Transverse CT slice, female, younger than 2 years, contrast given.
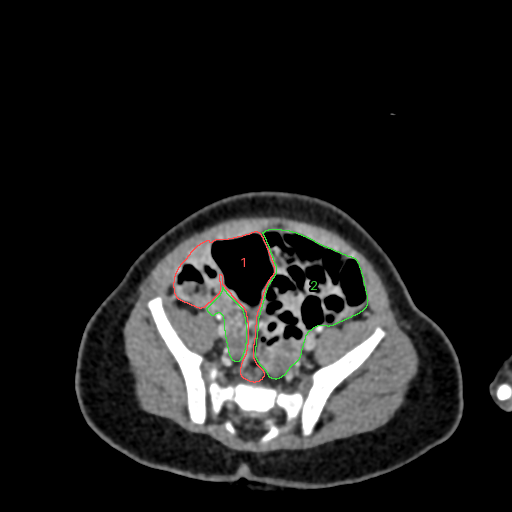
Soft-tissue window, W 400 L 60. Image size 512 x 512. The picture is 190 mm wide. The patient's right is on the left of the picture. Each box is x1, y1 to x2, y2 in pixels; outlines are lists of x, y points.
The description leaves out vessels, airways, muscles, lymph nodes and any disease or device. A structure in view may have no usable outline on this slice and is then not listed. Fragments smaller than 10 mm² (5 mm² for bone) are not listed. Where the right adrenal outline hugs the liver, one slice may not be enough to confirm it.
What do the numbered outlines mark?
1: large intestine
2: small intestine
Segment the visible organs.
| Organ or tissue | Where |
|---|---|
| Small intestine | outline [222, 287, 242, 308, 245, 317, 246, 343, 243, 355, 239, 361, 232, 360, 229, 355, 225, 337, 223, 316, 219, 312, 211, 315, 206, 309, 220, 294]; outline [268, 229, 296, 232, 355, 258, 368, 300, 359, 313, 333, 325, 318, 325, 310, 330, 305, 336, 299, 359, 276, 379, 268, 376, 255, 357, 258, 317, 267, 286, 276, 272, 262, 233] |
| Large intestine | outline [254, 231, 263, 237, 274, 266, 256, 316, 253, 357, 264, 376, 255, 382, 240, 374, 248, 343, 246, 312, 222, 284, 222, 276, 219, 275, 219, 293, 201, 308, 178, 299, 173, 287, 178, 267, 197, 245, 206, 240, 227, 239] |
| Bones | outline [157, 297, 161, 299, 163, 311, 181, 342, 188, 350, 201, 357, 199, 370, 205, 389, 205, 416, 201, 423, 194, 422, 191, 418, 186, 382, 182, 370, 159, 332, 148, 306, 148, 303]; outline [377, 328, 384, 333, 383, 336, 369, 355, 330, 392, 307, 434, 304, 433, 302, 423, 302, 405, 291, 418, 286, 409, 275, 400, 265, 411, 245, 410, 232, 398, 225, 399, 217, 411, 213, 408, 210, 392, 210, 386, 213, 383, 221, 389, 235, 388, 243, 384, 274, 390, 277, 396, 299, 394, 303, 404, 313, 385, 314, 374, 365, 341]; x1=226 y1=424 x2=233 y2=431; x1=263 y1=426 x2=278 y2=441; x1=498 y1=386 x2=510 y2=398 |
| Skin surface | outline [254, 190, 299, 192, 326, 200, 344, 210, 379, 243, 413, 298, 445, 333, 461, 370, 463, 407, 455, 428, 438, 445, 416, 459, 371, 479, 335, 487, 292, 489, 245, 477, 212, 483, 161, 471, 119, 452, 88, 424, 76, 395, 76, 360, 82, 335, 96, 309, 138, 256, 171, 226, 215, 200]; x1=487 y1=352 x2=511 y2=413 |